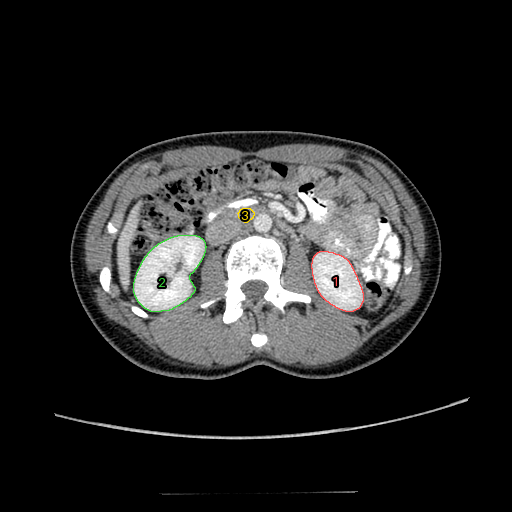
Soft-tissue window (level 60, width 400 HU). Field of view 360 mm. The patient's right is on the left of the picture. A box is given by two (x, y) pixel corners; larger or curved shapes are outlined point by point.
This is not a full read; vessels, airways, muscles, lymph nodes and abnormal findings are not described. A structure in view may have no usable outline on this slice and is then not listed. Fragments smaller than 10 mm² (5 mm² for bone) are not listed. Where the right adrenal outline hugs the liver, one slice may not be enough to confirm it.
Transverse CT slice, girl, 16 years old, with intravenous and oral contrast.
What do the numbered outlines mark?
1: left kidney
2: right kidney
3: duodenum
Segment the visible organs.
- Liver: outline (138, 202) (139, 208) (137, 219) (127, 246) (128, 275) (127, 287) (125, 288) (123, 286) (120, 276) (118, 263) (118, 245) (122, 231) (128, 218) (133, 208); about 3.8 cm² on this slice
- Large intestine: outline (248, 159) (283, 163) (291, 169) (291, 174) (282, 181) (210, 199) (204, 203) (207, 210) (204, 222) (192, 233) (169, 235) (142, 255) (134, 257) (131, 254) (141, 202) (146, 195) (166, 182) (200, 168); (364, 280)-(390, 311); about 34.5 cm² on this slice
- Right kidney: outline (177, 235) (196, 235) (205, 242) (204, 255) (189, 276) (195, 290) (190, 297) (172, 309) (150, 311) (144, 308) (134, 295) (133, 282) (136, 272) (144, 257) (154, 246); about 19.8 cm² on this slice
- Small intestine: outline (245, 197) (254, 198) (257, 201) (257, 203) (225, 208) (210, 221) (207, 222) (209, 214) (209, 208) (207, 206) (208, 203) (215, 200) (231, 201); outline (297, 165) (317, 166) (333, 176) (346, 176) (377, 203) (400, 241) (400, 268) (393, 287) (379, 278) (365, 280) (349, 257) (324, 248) (303, 235) (299, 227) (309, 214) (299, 197) (262, 189) (286, 181); about 41.7 cm² on this slice
- Duodenum: (237, 208)-(254, 222)
- Spinal canal: (243, 280)-(266, 299)
- Left kidney: (311, 251)-(363, 311); about 11.4 cm² on this slice
- Skeleton: (100, 268)-(110, 291); (108, 223)-(116, 233); (132, 306)-(147, 317); (201, 301)-(212, 307); outline (250, 236) (274, 239) (280, 247) (283, 259) (280, 285) (288, 291) (309, 296) (310, 301) (308, 303) (289, 301) (279, 308) (264, 297) (268, 285) (263, 280) (249, 279) (240, 286) (245, 296) (240, 302) (242, 314) (236, 320) (225, 323) (223, 316) (227, 297) (225, 294) (228, 280) (227, 255) (236, 242); (251, 334)-(267, 346); (405, 267)-(411, 273)
- Outer skin contour: outline (232, 130) (306, 132) (360, 142) (384, 154) (419, 191) (439, 234) (439, 278) (419, 322) (387, 355) (352, 373) (325, 379) (299, 377) (263, 365) (216, 379) (171, 377) (134, 364) (95, 327) (78, 297) (70, 267) (74, 230) (90, 198) (124, 159) (150, 144) (179, 136)